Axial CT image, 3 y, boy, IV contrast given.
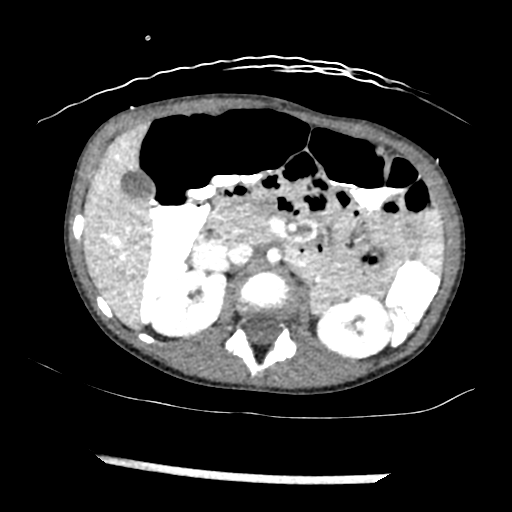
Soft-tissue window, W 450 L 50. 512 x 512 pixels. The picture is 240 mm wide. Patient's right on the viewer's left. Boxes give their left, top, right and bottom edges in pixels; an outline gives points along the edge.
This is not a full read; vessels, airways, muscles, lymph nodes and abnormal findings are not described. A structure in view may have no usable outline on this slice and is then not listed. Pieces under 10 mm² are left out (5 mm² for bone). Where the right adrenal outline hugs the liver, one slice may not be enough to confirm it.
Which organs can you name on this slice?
Spinal canal, liver, gallbladder, pancreas, duodenum, small intestine, large intestine, right kidney and left kidney.
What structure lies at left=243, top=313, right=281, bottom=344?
Spinal canal.
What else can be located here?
- Liver: outline (143, 122) (146, 125) (137, 146) (136, 165) (123, 169) (117, 178) (120, 195) (128, 202) (145, 204) (150, 214) (151, 250) (141, 291) (139, 328) (134, 329) (102, 297) (90, 275) (83, 247) (84, 204) (108, 146) (119, 135)
- Gallbladder: left=118, top=169, right=153, bottom=202
- Pancreas: left=209, top=202, right=281, bottom=246
- Duodenum: left=189, top=221, right=230, bottom=272
- Small intestine: outline (303, 150) (310, 154) (329, 186) (346, 188) (351, 199) (366, 212) (376, 211) (387, 198) (403, 193) (424, 178) (437, 200) (443, 220) (445, 255) (442, 272) (426, 266) (417, 257) (409, 257) (397, 266) (381, 299) (370, 292) (357, 292) (344, 301) (331, 303) (315, 315) (310, 308) (309, 286) (287, 266) (281, 248) (282, 243) (298, 231) (299, 225) (256, 201) (232, 202) (212, 208) (212, 199) (219, 190) (238, 184) (252, 184) (278, 171) (293, 155)
- Large intestine: outline (236, 106) (277, 108) (300, 116) (313, 125) (370, 140) (391, 154) (409, 158) (421, 177) (400, 193) (386, 197) (376, 209) (366, 210) (355, 201) (346, 186) (328, 183) (314, 157) (302, 149) (290, 156) (280, 168) (255, 181) (238, 182) (218, 189) (211, 198) (210, 211) (190, 245) (187, 255) (189, 268) (176, 275) (157, 294) (149, 323) (143, 326) (141, 303) (153, 245) (148, 202) (154, 196) (154, 184) (138, 166) (138, 148) (147, 125) (165, 114) (218, 114); outline (410, 259) (418, 260) (426, 268) (438, 274) (441, 281) (435, 296) (413, 334) (402, 344) (390, 348) (393, 327) (384, 298) (398, 268)
- Right kidney: outline (193, 269) (199, 269) (207, 275) (224, 274) (226, 287) (219, 316) (209, 327) (194, 335) (175, 337) (157, 332) (152, 326) (151, 315) (158, 296) (180, 274)
- Left kidney: outline (362, 293) (373, 295) (382, 303) (390, 321) (390, 338) (377, 353) (368, 357) (353, 358) (328, 348) (318, 337) (317, 325) (322, 315) (333, 304) (344, 303)
- Skeleton: left=72, top=214, right=83, bottom=239; left=99, top=300, right=109, bottom=314; left=140, top=335, right=150, bottom=341; outline (238, 329) (242, 330) (245, 334) (253, 358) (259, 366) (264, 362) (266, 356) (273, 349) (275, 341) (284, 329) (288, 331) (289, 338) (296, 346) (295, 353) (291, 357) (286, 358) (282, 361) (276, 361) (252, 375) (244, 361) (239, 356) (235, 355) (226, 348) (226, 342); left=240, top=272, right=288, bottom=307
- Outer skin contour: outline (205, 94) (254, 97) (326, 116) (367, 121) (407, 138) (437, 162) (459, 207) (465, 251) (461, 277) (449, 309) (435, 335) (418, 354) (384, 375) (347, 389) (307, 395) (270, 393) (211, 387) (180, 379) (134, 356) (98, 325) (74, 283) (64, 243) (65, 212) (78, 159) (94, 132) (114, 115) (143, 104)